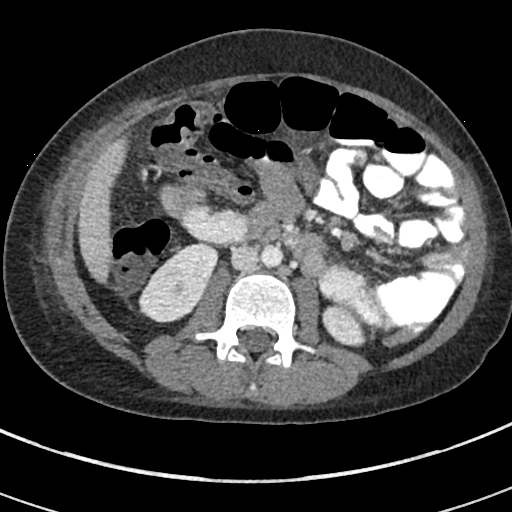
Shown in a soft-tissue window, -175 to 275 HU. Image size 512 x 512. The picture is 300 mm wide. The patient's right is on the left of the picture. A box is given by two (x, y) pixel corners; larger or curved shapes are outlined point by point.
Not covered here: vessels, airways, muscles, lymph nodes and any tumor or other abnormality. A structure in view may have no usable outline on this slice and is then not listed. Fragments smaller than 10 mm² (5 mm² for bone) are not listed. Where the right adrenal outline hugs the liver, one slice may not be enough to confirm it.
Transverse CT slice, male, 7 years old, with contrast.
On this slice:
| Label | Position |
|---|---|
| Liver | outline (126, 134) (129, 136) (127, 155) (115, 175) (109, 193) (108, 280) (100, 284) (90, 275) (82, 259) (78, 236) (79, 203) (86, 181) (101, 156) (116, 140) |
| Large bowel | outline (149, 216) (159, 216) (167, 221) (173, 231) (173, 239) (164, 257) (150, 272) (141, 288) (129, 297) (121, 297) (114, 288) (110, 265) (112, 229) (122, 224) (139, 222); outline (192, 98) (210, 100) (223, 111) (222, 119) (207, 126) (195, 143) (234, 173) (250, 181) (256, 194) (252, 204) (237, 205) (217, 191) (173, 179) (149, 158) (144, 144) (148, 127) (156, 119) (165, 116) (178, 101); (295, 155)-(318, 196); (380, 328)-(417, 348) |
| Right kidney | outline (193, 243) (205, 244) (218, 253) (217, 262) (200, 298) (193, 309) (181, 319) (165, 322) (149, 317) (138, 306) (144, 286) (161, 264) |
| Small bowel | outline (287, 75) (314, 78) (374, 101) (420, 133) (450, 170) (467, 225) (468, 258) (457, 287) (422, 332) (407, 326) (384, 333) (372, 331) (349, 307) (327, 299) (315, 280) (301, 271) (295, 257) (277, 239) (235, 245) (209, 243) (192, 235) (162, 209) (159, 191) (168, 181) (200, 188) (211, 200) (227, 206) (247, 210) (256, 204) (261, 189) (253, 169) (215, 151) (207, 142) (207, 133) (213, 124) (224, 118) (223, 97) (231, 84) (256, 78) (279, 79) with a hole (306, 152) (316, 160) (321, 176) (311, 201) (351, 219) (361, 234) (378, 243) (413, 249) (431, 242) (433, 249) (420, 260) (424, 268) (422, 272) (374, 285) (351, 266) (329, 262) (328, 243) (324, 237) (295, 224) (306, 202) (295, 180) (292, 165) (299, 154) with a hole (355, 166) (364, 170) (362, 181) (375, 197) (386, 198) (407, 192) (424, 204) (444, 209) (447, 213) (434, 219) (416, 217) (393, 222) (382, 212) (360, 212) (359, 190) (352, 171) |
| Left kidney | (322, 305)-(364, 347) |
| Bone | outline (252, 275) (271, 276) (287, 287) (294, 306) (293, 340) (300, 346) (313, 350) (296, 347) (291, 352) (290, 364) (287, 367) (281, 363) (267, 361) (277, 354) (282, 356) (274, 349) (279, 336) (268, 326) (248, 324) (236, 330) (238, 343) (227, 351) (229, 353) (234, 350) (244, 358) (243, 361) (232, 361) (227, 356) (220, 359) (217, 355) (218, 342) (215, 339) (196, 337) (196, 334) (216, 332) (222, 327) (230, 290) (241, 278) |
| Body surface (skin) | outline (251, 28) (326, 34) (386, 56) (420, 79) (452, 111) (485, 158) (510, 210) (510, 326) (479, 367) (453, 389) (411, 407) (349, 421) (267, 425) (159, 419) (103, 405) (66, 388) (40, 368) (20, 341) (1, 292) (1, 240) (18, 189) (37, 155) (83, 105) (129, 72) (197, 40) |